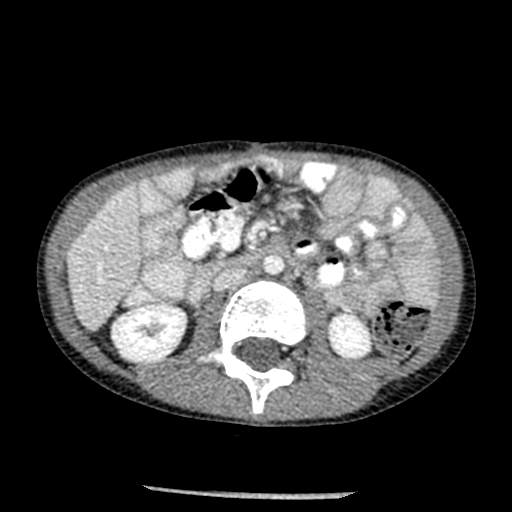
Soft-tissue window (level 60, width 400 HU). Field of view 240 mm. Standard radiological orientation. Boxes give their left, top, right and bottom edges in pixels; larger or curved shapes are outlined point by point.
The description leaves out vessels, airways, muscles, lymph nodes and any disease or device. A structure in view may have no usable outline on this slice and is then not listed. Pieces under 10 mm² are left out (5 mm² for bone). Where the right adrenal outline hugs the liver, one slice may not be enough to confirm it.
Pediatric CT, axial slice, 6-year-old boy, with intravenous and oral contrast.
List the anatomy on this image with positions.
[{"structure": "spinal canal", "location": ["left=241, top=339, right=280, bottom=372"]},
{"structure": "liver", "location": ["outline (132, 180) (136, 183) (139, 226) (138, 273) (111, 314) (92, 331) (82, 326) (74, 308) (66, 251) (102, 203)"]},
{"structure": "duodenum", "location": ["outline (268, 244) (276, 244) (285, 247) (295, 259) (305, 264) (306, 267) (302, 270) (297, 269) (276, 253) (270, 252) (261, 257) (259, 272) (245, 266) (230, 266) (224, 268) (211, 281) (212, 290) (208, 298) (203, 303) (193, 307) (188, 304) (186, 301) (186, 293) (194, 271) (199, 265) (217, 258) (252, 252)"]},
{"structure": "small intestine", "location": ["outline (241, 154) (337, 164) (371, 172) (400, 185) (427, 218) (437, 242) (442, 268) (437, 307) (393, 299) (381, 304) (365, 320) (351, 311) (330, 305) (324, 294) (345, 286) (350, 272) (346, 257) (317, 235) (324, 203) (308, 189) (282, 181) (263, 164) (255, 162) (236, 165) (219, 179) (196, 185) (185, 198) (184, 219) (176, 246) (184, 261) (196, 263) (189, 271) (181, 299) (174, 303) (145, 301) (122, 306) (142, 269) (138, 181) (179, 166) (209, 166)"]},
{"structure": "large intestine", "location": ["outline (243, 166) (263, 168) (269, 175) (269, 184) (260, 194) (253, 215) (242, 232) (239, 248) (231, 253) (215, 247) (195, 259) (187, 259) (180, 250) (180, 236) (186, 224) (188, 204) (199, 194) (220, 187) (228, 176)", "outline (299, 237) (312, 238) (341, 256) (346, 268) (346, 277) (342, 285) (325, 290) (318, 284) (315, 277) (317, 269) (316, 266) (295, 254) (290, 247) (292, 242)", "outline (393, 302) (403, 302) (425, 308) (433, 314) (433, 324) (428, 335) (401, 359) (396, 359) (382, 352) (376, 346) (373, 338) (372, 319) (375, 313) (381, 307)"]},
{"structure": "right kidney", "location": ["outline (154, 303) (176, 306) (186, 313) (187, 323) (183, 336) (174, 350) (159, 361) (153, 363) (128, 361) (117, 352) (112, 344) (110, 339) (112, 323) (128, 310)"]},
{"structure": "left kidney", "location": ["left=327, top=312, right=371, bottom=359"]},
{"structure": "bones", "location": ["outline (259, 282) (284, 286) (296, 296) (303, 309) (305, 333) (293, 344) (272, 337) (249, 335) (231, 346) (231, 353) (257, 372) (264, 373) (276, 368) (287, 370) (293, 376) (287, 385) (270, 391) (262, 411) (254, 413) (251, 394) (244, 381) (229, 376) (224, 365) (213, 357) (207, 359) (210, 354) (222, 350) (221, 318) (231, 297) (240, 289)"]},
{"structure": "skin surface", "location": ["outline (211, 140) (301, 140) (362, 148) (410, 168) (440, 193) (459, 221) (469, 245) (475, 274) (475, 309) (471, 329) (461, 351) (435, 381) (407, 400) (357, 421) (322, 427) (250, 427) (190, 419) (136, 403) (96, 383) (65, 356) (46, 326) (36, 285) (40, 241) (60, 200) (80, 180) (115, 162) (163, 148)"]}]